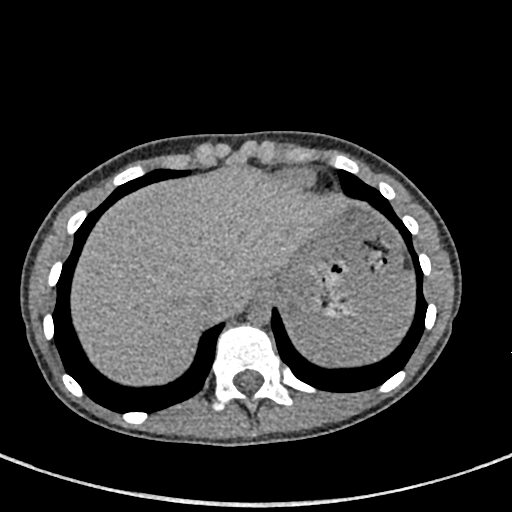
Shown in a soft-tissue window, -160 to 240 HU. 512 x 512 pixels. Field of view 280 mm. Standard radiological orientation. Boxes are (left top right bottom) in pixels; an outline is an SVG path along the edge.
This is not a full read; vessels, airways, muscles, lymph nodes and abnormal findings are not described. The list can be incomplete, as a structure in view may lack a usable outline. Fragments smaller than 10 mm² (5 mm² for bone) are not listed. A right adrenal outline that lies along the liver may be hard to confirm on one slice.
CT, axial slice, 13 y, girl.
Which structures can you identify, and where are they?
Right lung: outline M155 170L184 173L152 181L116 199L97 218L81 246L69 284V318L75 337L87 361L106 380L126 388H159L175 382L190 369L198 353L200 339L207 330L220 325L221 329L215 340L211 366L196 392L154 411H115L95 401L64 366L54 339L57 284L62 267L72 253L76 231L88 215L119 186Z
Liver: outline M239 164L263 166L306 186L338 193L347 199L275 266L244 304L202 329L182 375L162 382L129 383L99 372L88 359L73 327L70 300L76 266L100 216L118 200L153 184L188 179Z
Vertebral canal: (234 370 263 395)
Esophagus: (255 279 274 301)
Left lung: outline M419 289L426 304L423 330L419 340L405 364L374 387L359 391H329L315 387L299 379L278 352L272 330L274 310L279 315L293 348L314 366L325 370H347L380 362L402 343L410 330L416 314Z; outline M340 170H344L352 174L368 186L374 188L389 203L395 215L410 234L411 251L399 229L379 209H377L365 199L351 197L344 192L340 183V177L338 175V172Z; (413 255 420 282)
Stomach: outline M354 200L374 209L396 231L404 247L402 266L380 281L355 309L337 319H315L284 309L276 292V268L330 215Z
Heart: (281 164 331 187)
Spleen: outline M407 270L414 273L415 280L411 319L401 339L382 358L353 366H324L308 359L290 338L283 314L321 322L341 320L359 309L385 281Z
Bone: (43 315 53 339); (48 262 61 285); (63 375 81 396); (67 210 85 233); (114 166 142 184); (123 412 146 424); outline M241 326L256 328L268 338L273 354L279 362V383L291 400L289 405L278 403L269 397H255L264 383V377L257 370L246 367L232 378L233 385L244 397H232L222 404L221 409L215 408V405L222 402L216 394L217 376L214 371L218 344L225 332Z; (283 368 313 392); (335 156 357 172); (380 182 394 199); (380 371 404 391); (403 216 418 234); (420 254 430 275); (425 304 436 328)
Body surface (skin): outline M272 130L315 132L361 146L404 174L436 209L455 245L461 273V296L449 337L435 362L412 389L378 413L337 431L291 441L233 447L154 441L113 431L73 411L57 397L42 375L28 342L20 305L24 260L50 209L83 175L140 144L183 135Z